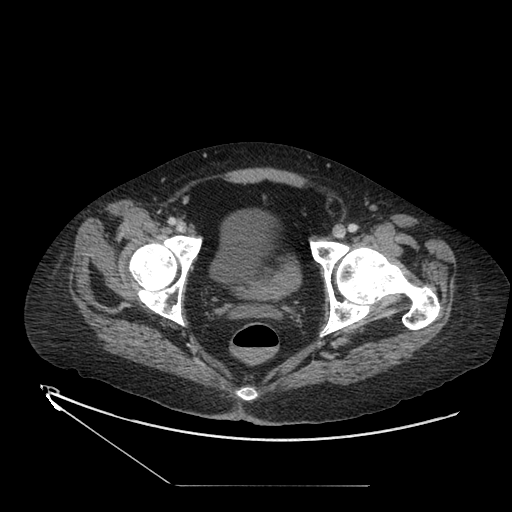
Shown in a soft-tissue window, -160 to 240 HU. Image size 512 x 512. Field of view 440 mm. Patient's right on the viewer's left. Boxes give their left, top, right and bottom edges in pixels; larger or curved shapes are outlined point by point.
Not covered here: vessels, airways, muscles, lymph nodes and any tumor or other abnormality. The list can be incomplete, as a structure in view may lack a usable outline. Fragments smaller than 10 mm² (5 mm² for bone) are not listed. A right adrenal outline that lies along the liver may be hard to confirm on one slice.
Pediatric CT, axial slice, 16-year-old boy, IV and oral contrast given.
On this slice:
[{"structure": "head of the right femur", "location": ["left=130, top=244, right=175, bottom=289"]},
{"structure": "bladder", "location": ["outline (292, 249) (296, 252) (302, 268) (302, 280) (297, 290) (284, 297) (273, 300) (248, 300) (237, 297) (230, 292) (229, 289) (232, 286) (255, 282) (265, 277) (273, 269) (280, 256)"]},
{"structure": "rectum", "location": ["left=229, top=322, right=279, bottom=366"]},
{"structure": "head of the left femur", "location": ["outline (359, 248) (378, 251) (390, 264) (399, 267) (412, 284) (433, 290) (440, 307) (437, 316) (424, 327) (417, 329) (407, 327) (402, 318) (411, 307) (412, 299) (402, 291) (389, 293) (371, 303) (356, 303) (346, 298) (338, 287) (337, 271) (344, 257)"]},
{"structure": "remaining bones", "location": ["outline (178, 235) (201, 239) (199, 250) (187, 270) (181, 292) (180, 306) (183, 325) (150, 309) (138, 295) (138, 291) (143, 288) (158, 290) (167, 285) (171, 287) (180, 278) (182, 266) (178, 257) (173, 251) (171, 252) (162, 244) (166, 238)", "left=237, top=388, right=257, bottom=399", "outline (323, 240) (337, 242) (349, 247) (349, 251) (334, 264) (331, 271) (330, 281) (336, 300) (342, 302) (347, 299) (356, 304) (368, 304) (370, 310) (360, 321) (354, 322) (352, 324) (353, 326) (348, 325) (321, 336) (320, 334) (328, 322) (330, 302) (323, 274) (324, 269) (321, 264) (314, 259) (310, 242)"]},
{"structure": "body surface (skin)", "location": ["outline (234, 142) (285, 144) (339, 162) (477, 242) (498, 264) (510, 285) (499, 333) (488, 359) (434, 389) (376, 413) (334, 423) (282, 427) (262, 427) (246, 421) (188, 415) (43, 359) (26, 335) (24, 300) (36, 266) (58, 233) (84, 207) (113, 188) (188, 152)"]}]